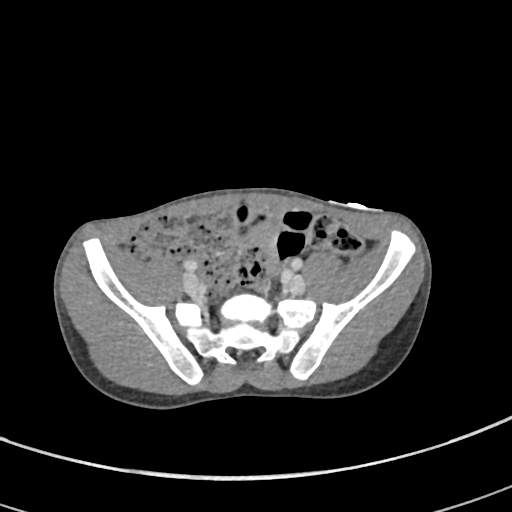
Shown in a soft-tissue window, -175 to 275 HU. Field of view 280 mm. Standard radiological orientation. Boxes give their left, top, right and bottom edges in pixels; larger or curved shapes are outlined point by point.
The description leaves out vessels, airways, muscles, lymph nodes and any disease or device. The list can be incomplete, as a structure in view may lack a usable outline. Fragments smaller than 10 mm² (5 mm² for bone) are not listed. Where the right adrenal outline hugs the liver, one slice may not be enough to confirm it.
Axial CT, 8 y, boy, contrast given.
Anatomy:
- Small intestine: outline (237, 204) (259, 210) (305, 210) (313, 213) (304, 252) (279, 272) (268, 295) (238, 287) (222, 303) (212, 307) (202, 291) (195, 259) (147, 261) (125, 250) (132, 230) (154, 216) (174, 214) (188, 222) (196, 222); 33.2 cm²
- Large intestine: left=307, top=213, right=366, bottom=256; 5.3 cm²
- Bones: outline (93, 238) (99, 241) (119, 282) (136, 301) (146, 306) (162, 306) (165, 309) (165, 315) (172, 329) (201, 370) (201, 378) (196, 383) (191, 384) (180, 377) (141, 326) (100, 288) (92, 274) (84, 248) (84, 243); outline (243, 294) (261, 298) (269, 305) (270, 311) (263, 320) (251, 320) (248, 324) (273, 337) (286, 326) (277, 310) (283, 300) (310, 300) (315, 305) (315, 312) (309, 321) (297, 329) (298, 338) (293, 347) (288, 351) (278, 351) (271, 359) (260, 360) (265, 351) (263, 346) (247, 349) (228, 346) (225, 351) (233, 360) (232, 363) (221, 362) (214, 356) (201, 353) (189, 339) (188, 328) (179, 322) (176, 306) (197, 305) (201, 326) (213, 334) (218, 334) (238, 323) (237, 320) (224, 316) (222, 307) (231, 298); outline (394, 231) (404, 234) (414, 246) (414, 251) (407, 263) (397, 277) (360, 308) (340, 330) (316, 368) (304, 379) (294, 376) (291, 371) (292, 362) (319, 321) (324, 304) (337, 305) (347, 302) (370, 283) (384, 260)
- Skin surface: outline (228, 188) (279, 188) (348, 208) (388, 210) (408, 218) (417, 227) (431, 261) (429, 297) (421, 326) (408, 354) (388, 377) (359, 393) (331, 399) (240, 396) (173, 409) (130, 405) (109, 397) (86, 380) (66, 348) (54, 304) (56, 266) (70, 237) (81, 226) (94, 220) (135, 214) (192, 194)